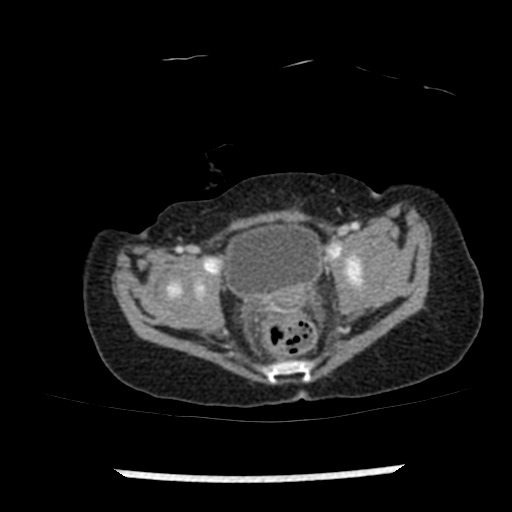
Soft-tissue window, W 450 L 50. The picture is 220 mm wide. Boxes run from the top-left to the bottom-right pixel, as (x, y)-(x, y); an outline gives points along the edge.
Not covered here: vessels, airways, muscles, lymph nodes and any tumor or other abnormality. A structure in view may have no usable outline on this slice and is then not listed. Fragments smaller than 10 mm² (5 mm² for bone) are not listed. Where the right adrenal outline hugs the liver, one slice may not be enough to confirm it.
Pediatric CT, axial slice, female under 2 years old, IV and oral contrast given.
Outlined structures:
Urinary bladder: outline (269, 224) (292, 224) (309, 230) (319, 246) (319, 274) (311, 284) (294, 287) (277, 295) (265, 298) (240, 297) (227, 282) (228, 249) (242, 232). Rectum: outline (294, 312) (303, 312) (310, 317) (318, 333) (317, 342) (311, 350) (303, 355) (291, 359) (278, 359) (265, 351) (259, 342) (260, 322) (268, 314) (288, 315). Uterus and cervix: outline (291, 290) (301, 291) (305, 294) (304, 303) (297, 310) (292, 312) (280, 312) (272, 308) (269, 302) (271, 298) (279, 296). The right femoral head is at (165, 279)-(184, 300). Other bones at outline (288, 361) (312, 362) (313, 366) (308, 372) (309, 379) (304, 379) (306, 374) (303, 371) (295, 371) (291, 373) (278, 373) (273, 376) (275, 382) (271, 382) (268, 379) (268, 376) (263, 371) (263, 368) (267, 368) (280, 362). The outer skin contour is at outline (292, 172) (346, 176) (363, 184) (374, 198) (379, 198) (393, 186) (412, 185) (426, 188) (444, 201) (455, 220) (479, 287) (479, 320) (462, 353) (442, 369) (372, 393) (288, 397) (243, 405) (234, 402) (201, 403) (159, 395) (123, 379) (106, 360) (86, 314) (84, 268) (97, 236) (114, 230) (143, 238) (160, 215) (174, 204) (212, 200) (245, 180).